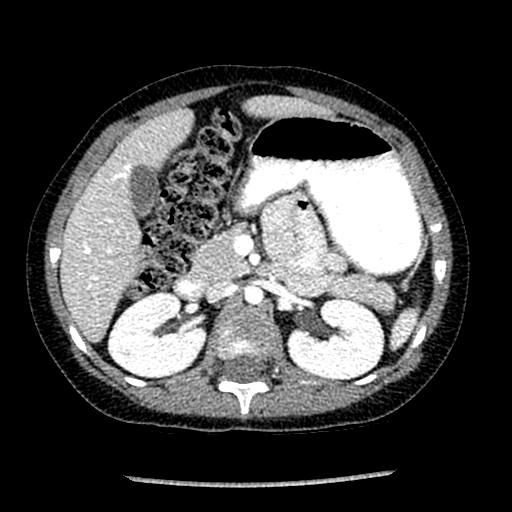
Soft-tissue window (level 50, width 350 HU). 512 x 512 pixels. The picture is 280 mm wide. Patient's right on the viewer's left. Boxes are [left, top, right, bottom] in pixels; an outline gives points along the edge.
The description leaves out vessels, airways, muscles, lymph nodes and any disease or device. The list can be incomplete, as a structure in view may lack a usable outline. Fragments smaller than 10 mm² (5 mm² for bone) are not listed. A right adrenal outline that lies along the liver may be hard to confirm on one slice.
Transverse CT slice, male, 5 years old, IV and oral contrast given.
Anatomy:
Vertebral canal: outline 242,356 256,357 260,360 262,364 262,371 257,378 251,381 240,382 231,380 227,377 225,373 225,366 227,362 231,358
Liver: outline 179,108 189,108 194,117 193,125 182,142 157,169 142,159 132,162 125,171 125,190 141,235 141,246 138,260 105,332 94,343 86,338 72,318 62,288 61,253 69,216 89,181 131,130 157,114; outline 263,95 294,97 309,100 325,106 334,112 332,114 288,113 272,117 258,117 249,114 245,110 244,104 252,98
Gallbladder: outline 137,162 144,162 148,164 152,168 157,181 157,190 153,205 149,213 144,216 138,214 134,209 130,200 127,187 128,171 132,165
Spleen: outline 415,301 418,302 420,305 417,320 405,341 396,349 392,349 389,345 389,337 392,327 402,311
Stomach: outline 287,115 315,115 357,122 373,129 392,145 407,173 423,224 423,242 412,265 394,275 375,275 356,267 333,243 302,185 274,197 252,215 244,215 234,209 233,197 248,161 252,139 263,125
Pancreas: outline 236,225 244,225 246,227 246,232 235,239 232,247 233,251 247,262 247,269 241,275 231,279 211,280 197,270 196,259 198,254 204,244 211,238 223,230; outline 341,275 368,276 388,283 393,289 395,295 393,307 386,313 382,313 370,305 352,297 332,295 327,290 328,282 329,280
Duodenum: outline 187,272 202,275 207,279 207,288 202,297 198,300 187,301 181,299 173,292 173,287 178,277; outline 266,262 272,262 280,266 283,270 283,275 278,278 271,274 265,276 257,274 255,272 255,269 259,265
Small bowel: outline 298,191 303,191 311,203 328,248 346,262 341,273 327,279 325,292 315,296 300,296 286,285 285,268 268,254 262,238 261,217 266,206
Large bowel: outline 219,106 237,118 241,136 233,147 229,175 217,203 215,225 196,250 191,265 166,289 130,296 128,288 143,255 146,227 157,207 160,189 174,158 192,144 202,128 213,122 213,112
Right kidney: outline 162,291 171,293 180,301 178,313 165,323 165,328 172,333 180,333 200,327 205,330 205,340 194,360 181,371 160,377 138,375 123,368 111,357 108,351 109,335 119,316 130,305
Left kidney: outline 334,299 350,300 367,308 377,318 383,332 383,350 378,362 367,372 351,378 332,379 314,375 299,367 288,351 288,337 296,328 303,328 319,339 325,339 333,333 334,328 322,317 320,308 325,302
Bone: [50, 248, 60, 262]; [70, 327, 86, 350]; [126, 378, 144, 386]; outline 223,381 232,381 239,384 260,381 265,384 267,389 263,392 256,392 249,401 247,412 243,413 238,397 233,392 222,391 219,388 220,383; [356, 375, 375, 384]; [413, 326, 425, 346]; [430, 224, 440, 231]; [435, 260, 445, 279]
Body surface (skin): outline 219,64 299,66 337,76 370,91 397,109 416,128 457,203 469,252 467,297 459,332 444,362 425,386 402,407 377,421 291,434 253,431 202,433 119,421 99,412 75,390 53,361 36,329 26,285 26,250 35,210 56,172 95,120 125,96 166,76